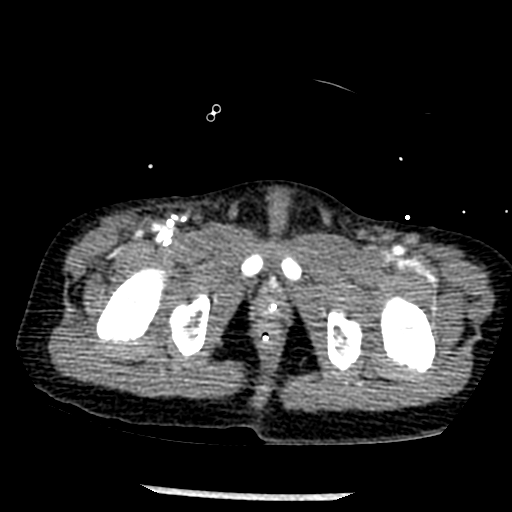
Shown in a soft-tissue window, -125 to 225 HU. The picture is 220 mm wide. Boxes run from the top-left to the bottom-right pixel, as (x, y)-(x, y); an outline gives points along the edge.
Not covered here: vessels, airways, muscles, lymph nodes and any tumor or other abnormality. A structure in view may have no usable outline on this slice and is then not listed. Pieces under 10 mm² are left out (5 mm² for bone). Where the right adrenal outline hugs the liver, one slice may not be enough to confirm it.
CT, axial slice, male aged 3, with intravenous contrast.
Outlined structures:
Right proximal femur: outline (147, 269) (159, 270) (163, 276) (163, 285) (159, 292) (157, 307) (144, 332) (137, 338) (127, 340) (102, 339) (98, 335) (96, 327) (110, 299) (128, 279). Rectum: outline (261, 320) (269, 322) (279, 322) (282, 325) (282, 334) (279, 348) (276, 355) (269, 361) (267, 361) (263, 357) (260, 351) (254, 330) (255, 324). Prostate at (259, 296)-(283, 319). Left proximal femur at outline (393, 297) (402, 298) (413, 304) (422, 311) (426, 318) (433, 338) (434, 355) (430, 365) (424, 371) (419, 372) (412, 367) (401, 364) (386, 353) (381, 329) (381, 317) (386, 303). Other bones at outline (201, 294) (205, 295) (209, 301) (204, 342) (196, 352) (185, 356) (179, 350) (172, 338) (170, 318) (173, 311) (178, 306) (182, 304) (186, 306) (191, 304); (242, 254)-(262, 275); (281, 258)-(301, 279); outline (333, 311) (341, 313) (345, 319) (357, 323) (361, 332) (359, 347) (360, 353) (355, 361) (344, 370) (332, 363) (327, 352) (328, 315). Skin surface: outline (266, 179) (312, 186) (371, 217) (466, 234) (510, 259) (510, 303) (495, 344) (472, 391) (446, 425) (431, 435) (404, 441) (282, 445) (236, 429) (165, 428) (105, 419) (62, 403) (38, 386) (20, 352) (19, 328) (40, 262) (53, 238) (68, 222) (89, 210) (121, 201) (198, 194).